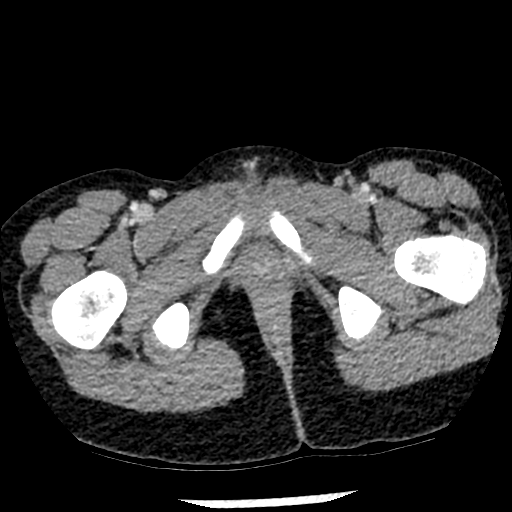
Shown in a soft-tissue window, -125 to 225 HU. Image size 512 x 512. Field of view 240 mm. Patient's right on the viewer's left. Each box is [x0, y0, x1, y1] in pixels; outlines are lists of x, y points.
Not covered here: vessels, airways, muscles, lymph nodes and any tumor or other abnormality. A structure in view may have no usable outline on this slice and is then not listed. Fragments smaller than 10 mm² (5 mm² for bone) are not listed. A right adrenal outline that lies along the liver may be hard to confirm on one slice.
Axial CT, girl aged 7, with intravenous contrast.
Structures:
[{"structure": "rectum", "location": ["[252, 274, 285, 350]"]},
{"structure": "right proximal femur", "location": ["outline 97,271 108,272 122,282 126,294 125,304 99,342 91,348 81,348 69,342 57,331 52,317 52,306 65,289"]},
{"structure": "left proximal femur", "location": ["outline 445,236 471,240 483,249 485,255 485,269 480,287 474,296 464,303 454,302 428,287 408,281 396,270 395,253 401,245 417,238"]},
{"structure": "other bones", "location": ["[153, 303, 189, 348]", "outline 235,217 238,217 243,223 241,233 226,254 220,267 214,272 209,273 204,269 203,261 210,252 216,237", "outline 274,212 278,212 293,226 299,237 301,251 310,258 309,261 306,261 298,252 283,243 275,234 270,225 270,220 273,217", "[338, 286, 381, 338]"]},
{"structure": "skin surface", "location": ["outline 250,145 278,146 325,161 345,160 383,147 431,149 466,158 496,179 510,209 510,302 479,378 462,405 443,426 413,439 352,449 305,449 273,459 233,465 184,465 130,457 93,446 73,433 49,405 24,362 1,302 1,223 37,194 84,174 105,169 128,169 162,178 174,177 213,154"]}]